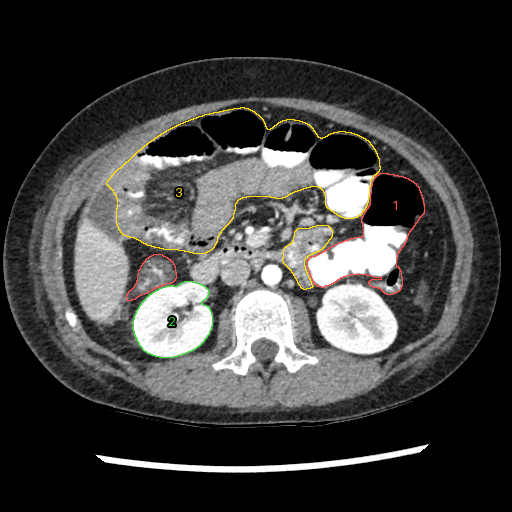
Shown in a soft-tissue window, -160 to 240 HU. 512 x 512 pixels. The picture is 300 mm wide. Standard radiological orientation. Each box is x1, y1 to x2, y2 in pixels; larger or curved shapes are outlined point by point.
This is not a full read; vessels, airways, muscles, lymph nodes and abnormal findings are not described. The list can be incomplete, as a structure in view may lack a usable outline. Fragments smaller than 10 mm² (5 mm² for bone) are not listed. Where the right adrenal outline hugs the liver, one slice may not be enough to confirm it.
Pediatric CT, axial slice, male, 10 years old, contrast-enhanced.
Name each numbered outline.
1: large bowel
2: right kidney
3: small bowel
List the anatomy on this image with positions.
- Vertebral canal: x1=251 y1=337 x2=278 y2=359
- Liver: outline [84, 219, 117, 242, 124, 250, 128, 262, 127, 280, 121, 301, 114, 313, 101, 323, 96, 323, 88, 317, 78, 299, 74, 283, 73, 249, 78, 228]
- Duodenum: outline [227, 242, 241, 242, 254, 249, 279, 250, 281, 257, 278, 262, 268, 258, 229, 257, 220, 265, 217, 277, 212, 283, 204, 284, 192, 279, 189, 274, 191, 266, 205, 259, 221, 245]
- Small bowel: outline [240, 107, 258, 114, 268, 129, 282, 120, 294, 119, 309, 124, 321, 138, 345, 131, 368, 140, 377, 153, 380, 169, 370, 181, 368, 202, 362, 213, 353, 218, 337, 215, 326, 207, 323, 191, 311, 186, 282, 198, 247, 196, 239, 199, 232, 219, 219, 234, 214, 247, 205, 253, 163, 249, 123, 235, 116, 224, 117, 199, 106, 184, 111, 175, 166, 130, 204, 114]; outline [316, 225, 328, 225, 332, 230, 332, 236, 322, 249, 305, 258, 305, 269, 313, 286, 303, 289, 300, 287, 291, 271, 283, 263, 283, 249, 292, 241, 294, 231, 297, 228, 308, 228]
- Large bowel: outline [153, 254, 162, 254, 173, 262, 176, 272, 175, 280, 171, 283, 156, 287, 147, 293, 138, 296, 135, 299, 127, 300, 126, 295, 136, 283, 140, 266, 146, 258]; outline [379, 173, 403, 176, 413, 181, 419, 187, 424, 203, 424, 213, 397, 254, 396, 265, 402, 277, 400, 290, 386, 294, 368, 283, 380, 277, 365, 274, 351, 274, 329, 285, 317, 286, 308, 271, 307, 260, 339, 242, 363, 235, 361, 218, 370, 203, 372, 181]
- Right kidney: outline [184, 281, 199, 283, 209, 291, 201, 302, 209, 307, 212, 314, 209, 334, 199, 346, 181, 355, 159, 357, 147, 353, 134, 335, 133, 319, 136, 310, 155, 290, 170, 285, 176, 286]
- Left kidney: outline [340, 284, 366, 286, 375, 291, 387, 304, 397, 321, 397, 333, 388, 347, 376, 353, 360, 354, 335, 347, 323, 337, 316, 322, 316, 310, 322, 305, 324, 293]
- Bone: x1=66 y1=312 x2=75 y2=325; outline [257, 290, 272, 292, 283, 299, 292, 322, 293, 343, 298, 349, 307, 350, 315, 357, 317, 360, 315, 363, 304, 363, 295, 371, 289, 371, 284, 363, 275, 360, 279, 350, 278, 344, 262, 336, 251, 343, 250, 351, 255, 360, 244, 374, 238, 374, 227, 367, 214, 368, 214, 364, 230, 355, 236, 348, 237, 336, 233, 318, 237, 305, 244, 297]
- Body surface (skin): outline [229, 56, 310, 60, 383, 82, 427, 110, 459, 143, 479, 173, 491, 200, 499, 231, 501, 268, 495, 306, 481, 339, 468, 357, 444, 381, 418, 398, 364, 417, 327, 423, 270, 427, 173, 423, 124, 413, 75, 394, 40, 362, 20, 333, 1, 284, 1, 239, 16, 195, 45, 147, 79, 111, 126, 82, 176, 64]